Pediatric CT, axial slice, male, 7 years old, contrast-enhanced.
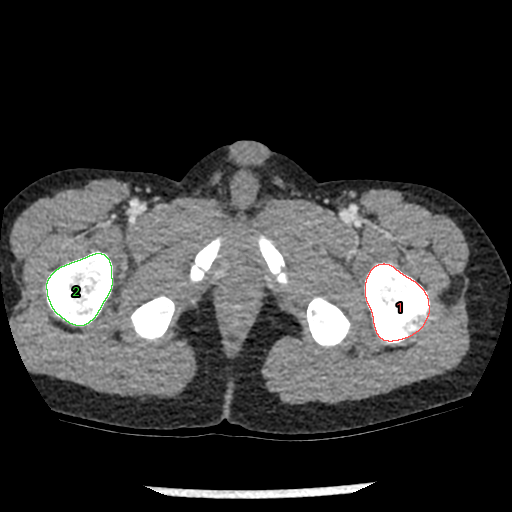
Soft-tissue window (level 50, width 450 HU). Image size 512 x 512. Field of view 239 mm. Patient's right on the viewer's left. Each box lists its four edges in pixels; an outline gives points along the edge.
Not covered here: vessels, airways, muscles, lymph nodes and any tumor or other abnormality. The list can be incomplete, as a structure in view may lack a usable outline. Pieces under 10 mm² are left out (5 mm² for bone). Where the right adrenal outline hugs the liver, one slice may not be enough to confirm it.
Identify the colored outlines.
1: left proximal femur
2: right proximal femur
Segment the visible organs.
| Label | Position |
|---|---|
| Right proximal femur | outline (95, 253) (104, 254) (109, 259) (111, 289) (95, 317) (84, 325) (75, 325) (54, 311) (47, 296) (46, 283) (50, 275) (59, 267) |
| Rectum | left=230, top=290, right=247, bottom=307 |
| Left proximal femur | outline (383, 263) (393, 266) (415, 281) (427, 295) (429, 305) (428, 316) (418, 331) (408, 337) (392, 341) (383, 340) (376, 333) (372, 313) (365, 297) (365, 282) (370, 270) |
| Other bones | left=131, top=296, right=174, bottom=339; outline (218, 238) (220, 241) (220, 245) (216, 257) (211, 263) (210, 267) (203, 273) (203, 277) (200, 280) (193, 281) (190, 277) (190, 272) (192, 266) (195, 263) (195, 258) (197, 254) (208, 244); outline (261, 237) (269, 240) (282, 256) (284, 264) (280, 268) (280, 271) (285, 274) (285, 283) (278, 281) (278, 275) (270, 271) (260, 251) (259, 240); left=306, top=297, right=350, bottom=346 |
| Outer skin contour | outline (236, 142) (262, 144) (325, 180) (385, 180) (426, 186) (449, 196) (469, 212) (510, 272) (510, 301) (487, 362) (467, 394) (451, 403) (398, 419) (346, 431) (305, 435) (263, 433) (232, 425) (183, 430) (134, 429) (66, 415) (46, 400) (24, 363) (1, 302) (1, 213) (22, 190) (55, 172) (96, 168) (177, 176) (211, 152) |